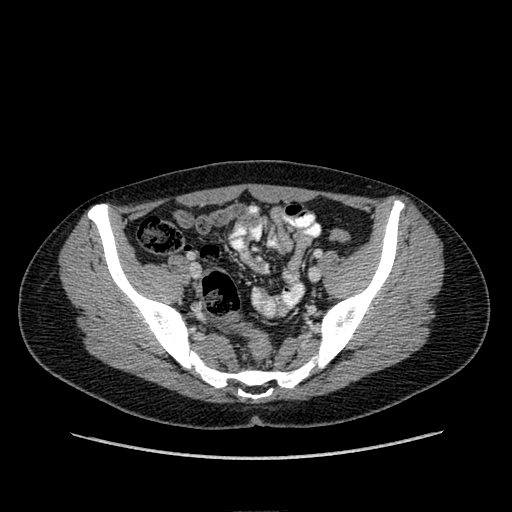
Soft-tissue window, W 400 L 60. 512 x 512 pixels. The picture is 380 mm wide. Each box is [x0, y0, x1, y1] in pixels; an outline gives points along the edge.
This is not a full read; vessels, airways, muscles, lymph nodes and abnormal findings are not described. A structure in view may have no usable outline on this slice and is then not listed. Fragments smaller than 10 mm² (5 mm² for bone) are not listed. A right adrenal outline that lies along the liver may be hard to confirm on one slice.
CT, axial slice, girl, 15 years old, with intravenous and oral contrast.
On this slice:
The large intestine is at [136, 214, 193, 257]; outline 207,242 215,242 220,246 221,261 239,290 242,314 269,335 272,348 266,359 251,358 237,339 213,325 205,315 202,307 204,267 199,247; [326, 225, 350, 244]. The small intestine is at outline 293,201 313,211 321,232 306,247 301,258 299,274 305,293 293,310 279,320 263,317 255,310 251,291 254,285 258,285 270,295 278,295 285,285 283,271 290,253 270,250 266,246 268,233 265,232 262,241 254,247 270,266 269,274 261,274 243,265 228,243 227,236 234,219 201,234 195,225 185,229 173,217 178,209 184,209 195,217 237,202 253,202 266,211 277,204. Bones: outline 100,204 108,207 110,227 126,279 140,295 164,303 180,315 187,330 189,349 205,366 230,374 245,371 290,374 311,361 314,365 308,374 290,388 281,386 275,378 250,385 234,377 227,377 223,387 216,387 207,382 194,365 189,368 182,365 161,345 138,308 113,280 97,226 88,216 88,212; [238, 388, 272, 399]; outline 395,201 402,203 403,207 399,212 396,251 388,276 372,298 348,342 326,364 319,366 316,357 323,341 321,330 323,319 335,305 361,293 371,282 379,265 385,227. Skin surface: outline 234,160 285,160 342,170 405,190 441,215 472,252 487,286 489,322 485,337 472,359 434,387 360,419 321,427 250,427 240,430 190,429 134,417 69,386 39,365 28,351 20,332 18,296 28,264 56,226 78,206 104,192 168,172.